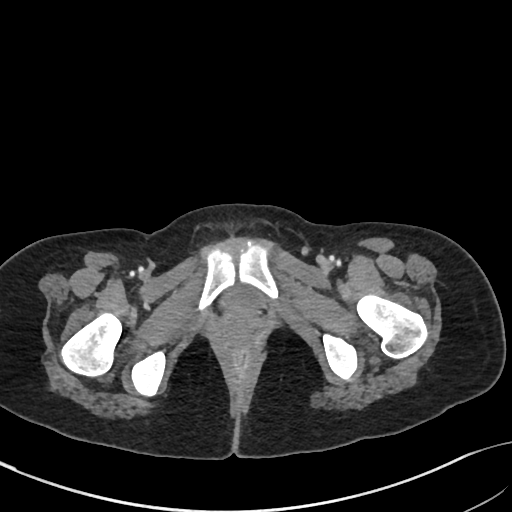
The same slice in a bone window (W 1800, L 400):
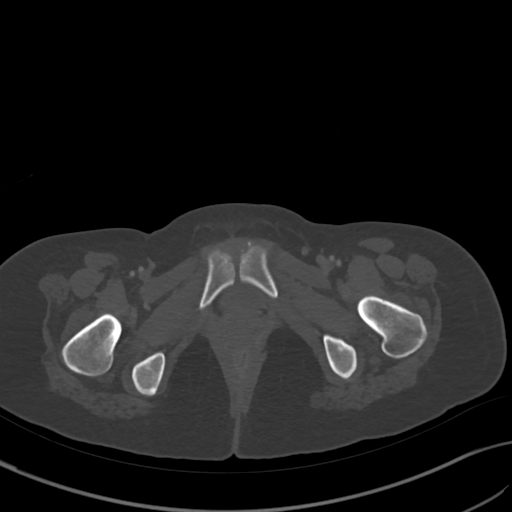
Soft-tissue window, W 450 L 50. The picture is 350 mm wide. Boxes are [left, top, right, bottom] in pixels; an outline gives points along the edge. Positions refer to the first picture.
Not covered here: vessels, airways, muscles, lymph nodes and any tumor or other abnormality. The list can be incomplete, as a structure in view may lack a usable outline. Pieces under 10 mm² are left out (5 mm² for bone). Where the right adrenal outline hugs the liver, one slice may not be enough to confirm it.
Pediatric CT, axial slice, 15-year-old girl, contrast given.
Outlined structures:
| Organ or tissue | Where |
|---|---|
| Urinary bladder | [218, 284, 267, 309] |
| Rectum | [233, 349, 249, 372] |
| Right proximal femur | outline 105,313 112,314 120,322 122,328 112,351 111,365 104,373 95,376 84,375 70,369 64,362 64,345 83,327 |
| Left proximal femur | outline 367,295 384,298 418,313 428,333 423,345 414,353 402,358 393,358 384,353 381,349 383,338 362,320 356,309 358,301 |
| Other bones | [131, 352, 165, 395]; outline 215,250 224,252 231,257 231,262 233,264 233,269 235,273 233,278 234,280 231,285 225,287 219,292 208,305 200,309 199,302 208,274 208,256; outline 248,242 250,242 253,246 258,246 265,250 266,265 277,289 277,297 273,298 258,287 240,279 240,257 248,250; [323, 334, 357, 379] |
| Skin surface | outline 220,204 276,206 319,224 407,224 449,238 477,263 497,300 505,332 505,360 498,378 478,396 399,433 325,451 280,457 184,459 143,455 71,439 1,409 1,262 26,246 51,236 108,228 152,232 188,212 |